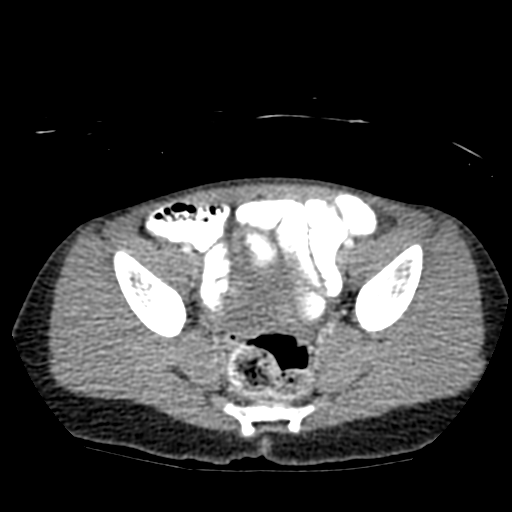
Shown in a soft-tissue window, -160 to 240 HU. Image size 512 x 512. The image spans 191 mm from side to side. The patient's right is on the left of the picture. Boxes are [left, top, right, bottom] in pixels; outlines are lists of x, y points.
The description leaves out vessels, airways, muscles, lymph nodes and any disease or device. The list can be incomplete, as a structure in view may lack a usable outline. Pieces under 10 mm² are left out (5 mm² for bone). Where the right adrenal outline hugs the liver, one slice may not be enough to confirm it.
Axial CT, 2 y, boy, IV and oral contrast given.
On this slice:
| Label | Position |
|---|---|
| Small intestine | [198, 235, 231, 332]; outline 343,193 363,198 376,214 377,227 370,235 351,236 341,243 336,263 343,280 343,290 321,321 315,327 307,328 300,321 285,264 278,260 256,267 252,263 245,237 232,225 234,210 253,200 332,198; 17.8 cm² |
| Large intestine | outline 178,199 223,200 230,205 223,232 204,252 198,251 190,242 172,242 160,239 150,234 146,229 146,218 151,211 161,204; 4.6 cm² |
| Urinary bladder | outline 234,234 243,238 247,258 254,268 265,269 277,263 283,266 292,294 297,329 274,325 235,330 223,324 225,303 234,268; 6.2 cm² |
| Rectum | outline 272,328 300,334 314,347 314,387 311,393 301,399 257,400 236,395 227,387 228,348 222,340 223,336; 8.2 cm² |
| Bones | outline 119,251 124,251 131,256 179,295 185,310 185,321 176,335 167,337 153,331 130,307 121,290 114,268 114,257; outline 259,400 267,402 271,406 280,404 285,408 298,409 307,406 313,406 314,408 300,420 297,431 292,431 289,429 289,419 277,418 272,420 252,421 250,424 254,430 249,435 245,435 242,432 242,425 240,421 233,415 226,412 224,408 227,404 231,404 239,408 245,408 256,404; outline 416,244 422,252 421,271 407,307 394,322 380,330 369,331 362,327 355,311 360,290 402,252 |
| Skin surface | outline 255,176 292,176 338,182 441,210 465,225 490,256 509,291 509,305 477,383 451,420 423,446 392,457 315,466 285,466 264,461 205,464 173,460 78,436 60,420 34,383 18,348 16,321 40,269 72,231 97,216 126,206 210,182 |